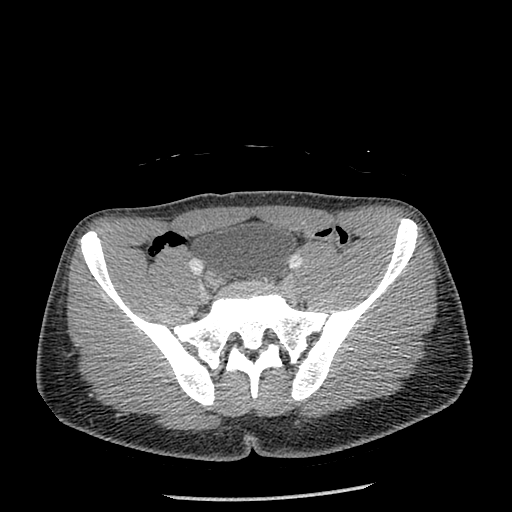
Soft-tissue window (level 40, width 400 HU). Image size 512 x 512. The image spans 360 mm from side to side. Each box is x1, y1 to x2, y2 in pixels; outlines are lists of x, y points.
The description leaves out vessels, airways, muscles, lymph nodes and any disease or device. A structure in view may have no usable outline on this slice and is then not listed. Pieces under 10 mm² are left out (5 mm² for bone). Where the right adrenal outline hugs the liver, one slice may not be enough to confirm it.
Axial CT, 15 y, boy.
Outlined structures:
Small intestine: outline [166, 230, 175, 230, 180, 232, 187, 237, 189, 243, 183, 247, 165, 249, 156, 257, 148, 257, 146, 254, 146, 250, 149, 241, 157, 234]. The large intestine is at x1=203 y1=271 x2=224 y2=289; x1=306 y1=224 x2=350 y2=247. Urinary bladder: outline [247, 222, 268, 223, 295, 237, 296, 247, 281, 276, 238, 279, 222, 277, 208, 268, 192, 251, 192, 242, 198, 236]. Bones: outline [404, 219, 411, 220, 417, 227, 411, 256, 348, 332, 318, 388, 302, 399, 292, 396, 292, 385, 300, 365, 320, 338, 320, 330, 305, 338, 305, 348, 294, 362, 269, 327, 263, 331, 256, 350, 246, 347, 241, 335, 233, 331, 221, 348, 219, 362, 214, 368, 200, 357, 192, 343, 183, 341, 182, 347, 206, 369, 213, 385, 213, 402, 204, 405, 183, 390, 162, 352, 105, 292, 85, 261, 81, 242, 85, 234, 94, 232, 101, 245, 109, 279, 124, 304, 138, 317, 163, 325, 172, 333, 177, 326, 205, 317, 219, 299, 278, 295, 295, 310, 328, 316, 352, 309, 367, 299, 383, 279, 392, 258, 398, 228]; outline [270, 345, 274, 345, 277, 348, 281, 364, 277, 366, 266, 367, 260, 372, 257, 384, 257, 395, 254, 397, 250, 390, 249, 376, 244, 371, 239, 369, 231, 371, 227, 369, 226, 365, 230, 353, 234, 349, 236, 349, 253, 363]. Skin surface: outline [256, 190, 391, 198, 409, 204, 424, 216, 447, 262, 469, 336, 472, 368, 459, 396, 440, 412, 381, 439, 330, 455, 300, 459, 260, 455, 236, 461, 178, 459, 102, 441, 64, 423, 38, 388, 36, 356, 50, 288, 73, 229, 84, 218, 101, 210, 138, 209, 198, 194].